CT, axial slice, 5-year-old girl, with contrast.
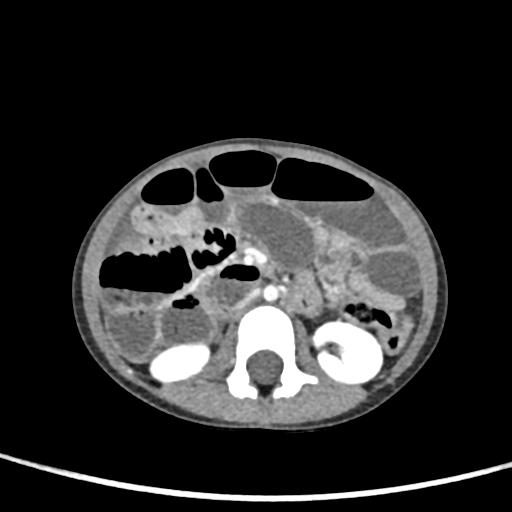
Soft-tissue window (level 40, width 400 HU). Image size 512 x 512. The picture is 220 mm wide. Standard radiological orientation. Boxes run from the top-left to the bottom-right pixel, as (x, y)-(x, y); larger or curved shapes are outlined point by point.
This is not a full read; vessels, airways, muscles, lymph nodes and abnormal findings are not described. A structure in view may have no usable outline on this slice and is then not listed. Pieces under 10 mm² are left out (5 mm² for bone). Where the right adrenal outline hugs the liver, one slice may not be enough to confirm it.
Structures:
| Label | Position |
|---|---|
| Small intestine | outline (242, 148) (325, 162) (369, 181) (389, 203) (409, 237) (420, 267) (420, 294) (409, 298) (403, 310) (361, 296) (344, 297) (331, 309) (312, 264) (291, 272) (277, 270) (266, 276) (260, 265) (232, 259) (216, 268) (205, 287) (212, 305) (228, 316) (213, 343) (175, 343) (141, 364) (124, 359) (106, 335) (96, 292) (98, 268) (108, 242) (135, 196) (152, 176) (167, 168) (200, 163) (214, 154) |
| Right kidney | outline (182, 344) (204, 344) (207, 346) (210, 351) (210, 357) (206, 366) (200, 372) (179, 381) (162, 382) (156, 379) (150, 373) (149, 365) (152, 359) (162, 351) |
| Duodenum | outline (230, 262) (240, 262) (257, 266) (262, 272) (263, 279) (261, 283) (251, 289) (242, 298) (234, 311) (225, 313) (212, 302) (208, 294) (208, 285) (216, 271) |
| Spinal canal | outline (260, 349) (273, 350) (282, 359) (282, 370) (280, 375) (275, 381) (269, 384) (263, 384) (255, 381) (251, 378) (247, 370) (248, 358) (253, 352) |
| Large intestine | outline (308, 268) (313, 272) (315, 277) (323, 302) (324, 310) (321, 314) (315, 317) (303, 318) (296, 314) (290, 308) (290, 292) (294, 275) (297, 272); outline (350, 298) (367, 300) (379, 306) (406, 314) (412, 318) (413, 324) (409, 337) (396, 356) (389, 356) (385, 352) (375, 329) (364, 328) (342, 318) (338, 314) (338, 306) (344, 300) |
| Left kidney | outline (331, 321) (356, 326) (377, 340) (383, 360) (381, 368) (373, 378) (360, 384) (341, 383) (331, 378) (320, 367) (317, 354) (323, 350) (327, 350) (335, 357) (342, 357) (340, 347) (335, 341) (328, 342) (319, 348) (315, 348) (313, 344) (312, 336) (315, 330) |
| Bones | outline (268, 306) (277, 308) (288, 317) (293, 331) (295, 365) (301, 372) (314, 376) (317, 382) (304, 383) (292, 396) (275, 398) (274, 391) (282, 385) (283, 360) (273, 350) (259, 349) (245, 362) (248, 384) (256, 390) (256, 396) (255, 398) (236, 397) (230, 392) (227, 379) (235, 367) (240, 322) (251, 310) |
| Skin surface | outline (256, 142) (285, 143) (324, 152) (391, 183) (423, 215) (443, 259) (447, 307) (433, 351) (414, 376) (390, 398) (368, 413) (336, 427) (297, 433) (264, 433) (211, 429) (182, 420) (142, 401) (113, 380) (89, 352) (76, 323) (72, 301) (74, 267) (82, 241) (104, 206) (129, 183) (184, 151) (213, 144) |